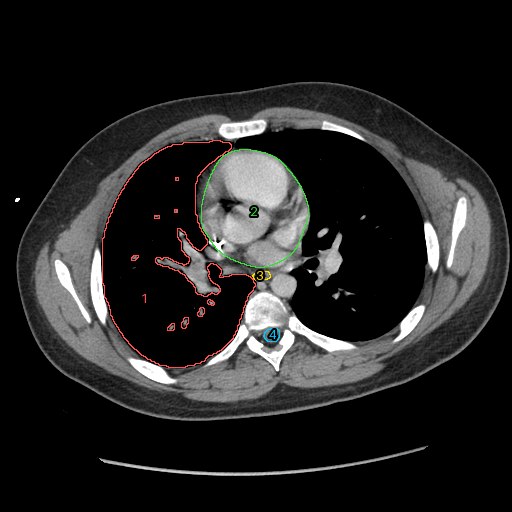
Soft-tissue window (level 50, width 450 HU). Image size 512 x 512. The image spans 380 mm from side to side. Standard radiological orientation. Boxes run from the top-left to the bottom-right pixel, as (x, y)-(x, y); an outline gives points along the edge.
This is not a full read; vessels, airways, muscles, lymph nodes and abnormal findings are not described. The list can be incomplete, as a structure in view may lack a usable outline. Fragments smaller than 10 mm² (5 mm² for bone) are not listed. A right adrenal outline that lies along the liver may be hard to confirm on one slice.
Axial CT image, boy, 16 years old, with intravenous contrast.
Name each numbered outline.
1: right lung
2: heart
3: esophagus
4: spinal canal
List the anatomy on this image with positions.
[{"structure": "spinal canal", "location": ["(263, 328)-(279, 341)"]},
{"structure": "right lung", "location": ["outline (212, 140) (229, 142) (231, 148) (210, 163) (195, 184) (195, 213) (207, 244) (201, 250) (196, 249) (178, 228) (177, 236) (181, 249) (189, 257) (188, 263) (183, 265) (167, 257) (157, 257) (155, 261) (184, 274) (195, 291) (204, 296) (220, 290) (208, 276) (207, 266) (210, 263) (221, 269) (220, 277) (246, 274) (253, 279) (255, 286) (247, 297) (233, 338) (221, 350) (194, 365) (168, 367) (141, 355) (114, 323) (102, 283) (102, 238) (118, 195) (142, 162) (172, 144) with a hole (185, 317) (188, 322) (183, 328) (181, 323)"]},
{"structure": "left lung", "location": ["outline (287, 130) (327, 130) (364, 142) (392, 166) (415, 201) (425, 241) (421, 287) (407, 312) (390, 329) (376, 337) (355, 341) (331, 337) (304, 324) (292, 308) (298, 287) (294, 270) (300, 268) (313, 274) (313, 284) (320, 286) (339, 270) (344, 258) (340, 252) (343, 234) (339, 230) (328, 247) (318, 249) (312, 255) (304, 253) (302, 241) (310, 226) (311, 212) (298, 176) (277, 155) (238, 143) (241, 138) with a hole (325, 225) (330, 227) (329, 232) (317, 238) (316, 233) with a hole (338, 287) (356, 295) (347, 298) (342, 295) (334, 300) (331, 295)", "(305, 258)-(317, 269)"]},
{"structure": "heart", "location": ["outline (239, 149) (265, 152) (279, 159) (295, 177) (307, 201) (307, 222) (296, 248) (286, 258) (269, 266) (255, 267) (230, 259) (215, 248) (202, 228) (201, 204) (210, 174) (223, 155)"]},
{"structure": "esophagus", "location": ["(252, 271)-(270, 280)"]},
{"structure": "bones", "location": ["outline (56, 260) (59, 260) (67, 268) (73, 289) (84, 309) (87, 312) (89, 316) (89, 321) (84, 317) (73, 296) (60, 282) (55, 268)", "outline (96, 251) (99, 253) (100, 257) (101, 290) (106, 307) (103, 322) (96, 313) (92, 301) (90, 287) (92, 262)", "outline (131, 359) (142, 360) (160, 367) (165, 374) (174, 381) (170, 383) (162, 383) (149, 378) (138, 371) (132, 365) (130, 361)", "outline (242, 325) (246, 327) (248, 334) (238, 344) (234, 351) (229, 356) (223, 359) (211, 364) (209, 363) (214, 357) (222, 352) (233, 341)", "(219, 120)-(265, 138)", "outline (262, 292) (267, 292) (275, 296) (280, 301) (280, 303) (277, 301) (273, 302) (267, 297) (265, 299) (272, 306) (259, 305) (255, 308) (255, 313) (260, 317) (256, 317) (250, 322) (247, 322) (245, 320) (245, 313) (248, 302) (257, 294)", "outline (286, 330) (289, 330) (293, 335) (293, 342) (282, 356) (279, 361) (278, 369) (276, 370) (274, 366) (264, 357) (253, 351) (249, 347) (247, 341) (250, 337) (253, 337) (262, 344) (262, 347) (260, 349) (270, 354) (275, 351) (277, 352) (281, 349) (282, 346) (279, 342)", "(250, 316)-(275, 329)", "outline (291, 317) (295, 317) (306, 328) (313, 332) (328, 338) (348, 343) (352, 346) (346, 349) (340, 348) (330, 351) (313, 342) (305, 335) (296, 330) (292, 330) (288, 325) (289, 319)", "outline (325, 121) (351, 130) (359, 135) (361, 138) (343, 131) (330, 128) (323, 128) (323, 123)", "outline (419, 306) (423, 307) (423, 312) (418, 322) (410, 332) (402, 338) (395, 341) (395, 339) (402, 331) (401, 323) (404, 318) (414, 308)", "(424, 224)-(439, 269)", "outline (461, 198) (465, 199) (466, 204) (465, 223) (456, 239) (452, 262) (448, 266) (447, 261) (452, 241) (452, 227) (454, 215) (456, 212) (458, 201)"]},
{"structure": "skin surface", "location": ["outline (294, 82) (344, 84) (381, 96) (460, 148) (488, 175) (499, 196) (510, 231) (510, 273) (494, 311) (479, 333) (452, 358) (399, 385) (311, 409) (235, 419) (186, 421) (147, 415) (103, 397) (56, 368) (39, 347) (26, 319) (18, 288) (16, 260) (28, 223) (70, 159) (101, 130) (138, 110) (182, 98)"]}]